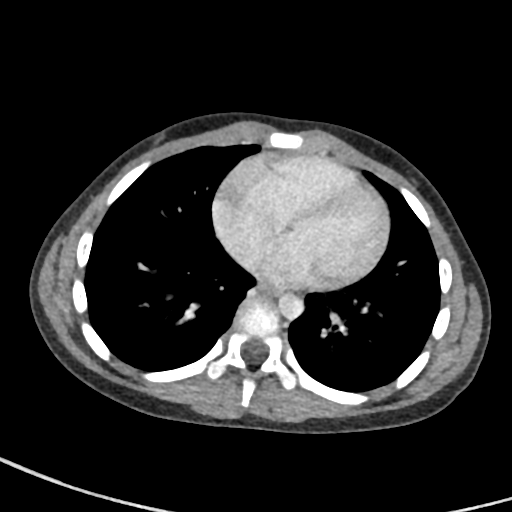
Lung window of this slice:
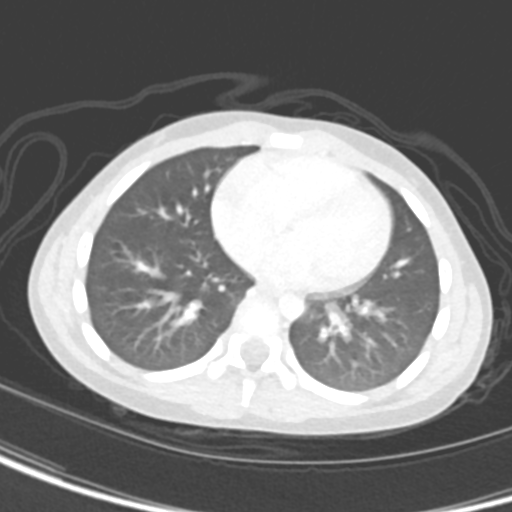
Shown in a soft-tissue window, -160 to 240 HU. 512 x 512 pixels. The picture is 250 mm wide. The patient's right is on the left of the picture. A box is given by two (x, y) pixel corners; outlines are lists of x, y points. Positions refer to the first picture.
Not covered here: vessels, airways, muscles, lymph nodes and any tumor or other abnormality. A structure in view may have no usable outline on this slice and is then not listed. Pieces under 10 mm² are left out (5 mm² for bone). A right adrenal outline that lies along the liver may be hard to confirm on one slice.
Axial CT, 5-year-old female, contrast given.
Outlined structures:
- Right lung: outline (252, 145) (258, 149) (240, 158) (219, 180) (209, 208) (214, 238) (254, 280) (236, 305) (229, 326) (198, 359) (178, 367) (143, 369) (120, 358) (94, 328) (86, 294) (86, 271) (94, 235) (104, 217) (149, 168) (167, 158) (207, 146) with a hole (137, 259) (156, 267) (160, 274) (151, 276) (138, 272) (133, 263) with a hole (159, 291) (172, 291) (178, 297) (174, 302) (164, 302) with a hole (194, 299) (202, 303) (198, 316) (189, 324) (175, 328) (171, 323)
- Nipple region of the right breast: (153, 132)-(164, 144)
- Heart: outline (270, 152) (303, 154) (335, 162) (357, 173) (379, 194) (387, 209) (388, 232) (379, 259) (365, 274) (330, 289) (288, 288) (258, 277) (224, 247) (214, 228) (214, 197) (239, 163) (251, 156)
- Spinal canal: (242, 340)-(266, 364)
- Esophagus: (259, 284)-(282, 296)
- Left lung: outline (370, 176) (396, 190) (427, 231) (437, 260) (439, 306) (417, 356) (396, 377) (376, 387) (348, 391) (313, 377) (296, 357) (288, 331) (290, 325) (308, 309) (308, 299) (328, 300) (351, 294) (386, 253) (392, 232) (392, 211) with a hole (354, 295) (360, 304) (369, 299) (376, 309) (384, 312) (385, 319) (382, 321) (372, 314) (360, 316) (351, 305) with a hole (331, 300) (351, 325) (348, 340) (338, 333) (322, 342) (317, 338) (319, 329) (329, 324) (324, 306)
- Nipple region of the left breast: (410, 176)-(418, 185)
- Skeleton: (73, 282)-(86, 311); (77, 234)-(91, 264); outline (84, 325) (89, 326) (105, 345) (108, 352) (107, 357) (101, 357) (88, 343) (83, 332); outline (143, 164) (145, 164) (146, 166) (141, 173) (117, 197) (112, 201) (109, 201) (108, 198) (119, 181) (130, 171); outline (236, 334) (243, 334) (246, 337) (239, 347) (239, 354) (243, 362) (242, 366) (238, 367) (227, 364) (215, 377) (209, 375) (206, 367) (198, 373) (172, 381) (152, 381) (148, 378) (148, 375) (151, 373) (173, 370) (196, 362) (205, 356) (218, 342) (220, 342) (221, 350) (214, 358) (214, 360) (217, 361) (227, 353) (230, 339); (242, 381)-(253, 404); (244, 307)-(276, 335); outline (268, 337) (276, 337) (281, 342) (281, 351) (279, 356) (280, 361) (294, 377) (296, 378) (297, 374) (286, 358) (290, 351) (299, 367) (317, 382) (335, 390) (360, 395) (364, 399) (358, 403) (339, 403) (307, 389) (298, 381) (296, 381) (292, 387) (287, 388) (277, 372) (265, 371) (262, 368) (270, 352) (269, 346) (266, 342); (270, 134)-(301, 147); outline (424, 353) (426, 353) (428, 356) (421, 370) (405, 385) (398, 385) (398, 379) (400, 376) (419, 356); (403, 190)-(429, 223); (433, 309)-(449, 337); (440, 260)-(451, 291)
- Outer skin contour: outline (222, 112) (251, 112) (313, 120) (355, 130) (398, 152) (436, 189) (477, 262) (490, 304) (489, 336) (479, 367) (468, 385) (447, 406) (415, 423) (346, 433) (285, 433) (202, 425) (156, 417) (114, 401) (78, 379) (53, 354) (34, 319) (29, 287) (36, 256) (54, 223) (111, 162) (136, 143) (183, 120)